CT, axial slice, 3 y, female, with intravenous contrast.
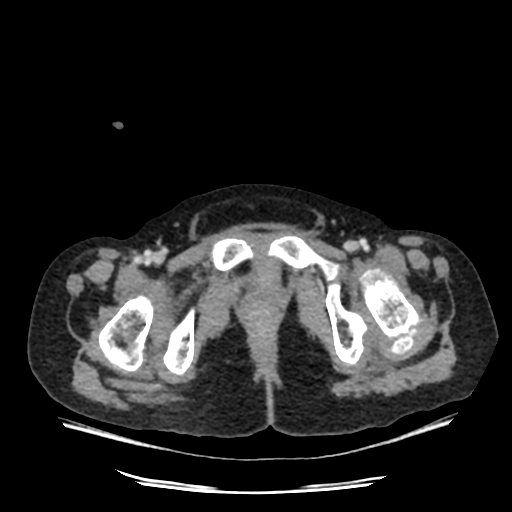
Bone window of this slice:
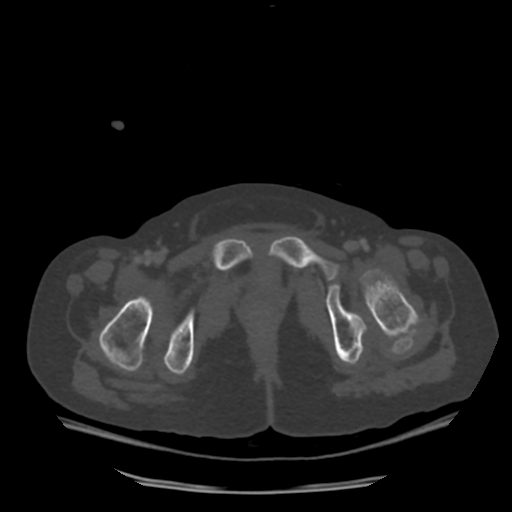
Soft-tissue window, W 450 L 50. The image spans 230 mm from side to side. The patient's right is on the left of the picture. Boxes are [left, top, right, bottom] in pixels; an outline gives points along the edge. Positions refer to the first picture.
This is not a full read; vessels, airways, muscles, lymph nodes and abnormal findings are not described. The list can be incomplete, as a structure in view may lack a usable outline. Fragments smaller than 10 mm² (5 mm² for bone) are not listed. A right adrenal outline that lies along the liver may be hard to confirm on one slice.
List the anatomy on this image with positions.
- Right proximal femur: outline 139,294 146,295 152,300 153,319 144,347 143,362 139,369 132,372 117,367 108,361 98,344 98,334 107,321 129,299; 6.0 cm²
- Rectum: outline 264,284 277,285 282,288 283,298 279,309 271,315 261,316 253,316 243,312 242,299 248,288 251,286; 2.3 cm²
- Left proximal femur: outline 378,269 389,272 395,278 417,315 418,329 413,335 411,350 400,357 390,357 387,354 386,345 390,339 369,313 362,295 362,277 368,272; 6.4 cm²
- Other bones: outline 192,310 194,354 191,363 186,370 182,374 176,374 168,369 163,361 163,357 168,348 171,333; outline 227,238 243,240 250,247 252,251 252,256 241,260 229,269 221,270 218,269 214,264 212,251 214,245 217,242; outline 284,236 295,236 300,238 324,260 337,265 337,273 335,277 329,280 322,267 316,262 310,263 301,268 295,268 280,257 269,255 268,252 271,243 274,240; outline 332,284 337,284 339,286 339,300 342,307 346,311 359,315 366,325 366,329 362,334 363,350 357,361 353,364 342,361 335,352 331,322 325,302 328,294 328,287
- Skin surface: outline 240,184 298,188 359,208 393,226 438,235 455,245 476,270 495,323 493,347 470,391 445,407 384,427 320,436 263,431 241,437 204,437 132,431 84,419 58,403 36,378 27,349 34,299 52,262 81,241 127,235 188,198